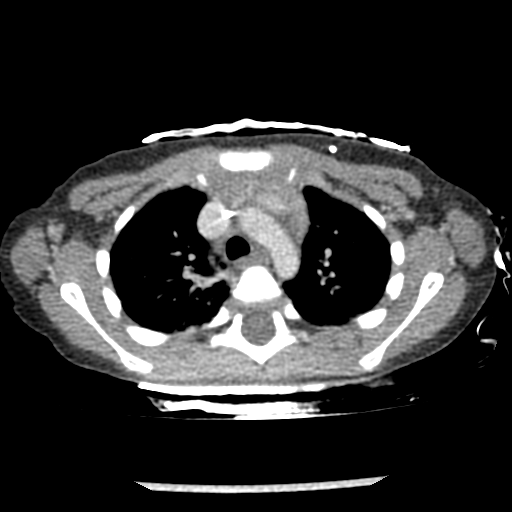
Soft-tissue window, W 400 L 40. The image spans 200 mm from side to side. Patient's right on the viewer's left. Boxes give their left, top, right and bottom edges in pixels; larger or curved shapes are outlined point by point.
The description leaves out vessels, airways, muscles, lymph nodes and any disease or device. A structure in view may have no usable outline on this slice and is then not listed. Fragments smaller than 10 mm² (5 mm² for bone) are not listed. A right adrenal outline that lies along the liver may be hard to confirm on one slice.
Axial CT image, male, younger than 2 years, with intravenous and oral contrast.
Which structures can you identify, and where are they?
- Right lung: outline (181, 188) (195, 190) (205, 198) (197, 212) (195, 228) (207, 245) (207, 268) (197, 271) (193, 264) (197, 256) (190, 251) (185, 255) (189, 263) (181, 267) (180, 275) (190, 283) (190, 291) (203, 291) (222, 284) (227, 288) (227, 294) (216, 311) (203, 321) (183, 322) (171, 328) (149, 327) (126, 311) (111, 273) (111, 253) (123, 229) (140, 211) (156, 197)
- Thymus: outline (240, 172) (264, 172) (271, 174) (290, 185) (298, 193) (305, 208) (305, 231) (302, 231) (298, 218) (291, 205) (279, 195) (256, 190) (228, 203) (214, 191) (227, 178)
- Esophagus: left=238, top=249, right=270, bottom=267
- Spinal canal: left=241, top=310, right=275, bottom=345
- Left lung: outline (309, 187) (361, 212) (376, 227) (389, 248) (389, 271) (380, 296) (370, 307) (352, 312) (341, 321) (303, 316) (284, 286) (297, 276) (302, 264) (303, 245) (312, 224) (305, 195) with a hole (326, 247) (332, 250) (328, 268) (336, 275) (322, 286) (315, 271) (321, 266) (319, 260)
- Bones: outline (70, 282) (73, 282) (79, 286) (89, 312) (104, 332) (125, 351) (149, 362) (152, 365) (152, 368) (148, 373) (142, 373) (128, 368) (121, 361) (116, 350) (82, 315) (63, 299) (60, 293) (60, 288) (62, 284); left=96, top=250, right=109, bottom=277; left=102, top=287, right=120, bottom=317; left=115, top=206, right=134, bottom=231; left=127, top=326, right=167, bottom=346; left=209, top=307, right=229, bottom=327; outline (275, 311) (279, 312) (283, 318) (289, 334) (295, 338) (295, 341) (277, 351) (263, 363) (259, 363) (247, 354) (233, 347) (223, 345) (212, 346) (212, 338) (225, 333) (232, 324) (236, 314) (240, 314) (242, 317) (242, 323) (240, 326) (241, 335) (251, 344) (257, 346) (265, 345) (276, 334) (276, 327) (272, 316); left=219, top=152, right=271, bottom=171; left=232, top=266, right=281, bottom=304; left=284, top=303, right=298, bottom=318; left=357, top=308, right=386, bottom=328; outline (429, 272) (440, 273) (442, 275) (443, 281) (441, 287) (388, 344) (379, 362) (370, 369) (365, 369) (359, 361) (365, 355) (373, 351) (380, 345) (404, 321) (414, 307) (418, 298) (422, 281); left=363, top=205, right=385, bottom=228; left=386, top=273, right=403, bottom=299; left=391, top=241, right=404, bottom=264
- Skin surface: outline (314, 131) (364, 138) (379, 146) (408, 152) (488, 208) (500, 237) (494, 254) (495, 280) (475, 316) (442, 349) (371, 383) (169, 386) (121, 379) (77, 365) (62, 356) (46, 337) (28, 326) (14, 311) (0, 270) (1, 240) (19, 214) (42, 203) (80, 167) (114, 152) (175, 136) (250, 136)